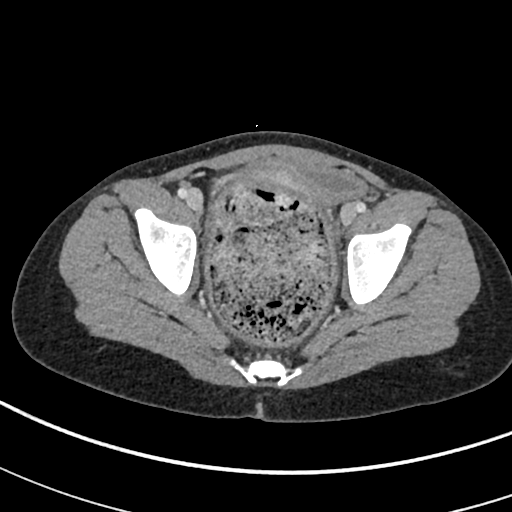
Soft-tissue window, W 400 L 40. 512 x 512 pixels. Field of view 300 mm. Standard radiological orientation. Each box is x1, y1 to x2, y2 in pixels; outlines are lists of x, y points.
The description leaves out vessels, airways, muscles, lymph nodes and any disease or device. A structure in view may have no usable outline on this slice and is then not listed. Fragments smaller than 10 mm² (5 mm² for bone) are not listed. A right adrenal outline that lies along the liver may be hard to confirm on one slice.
Axial CT, female, 10 years old, contrast given.
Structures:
[{"structure": "rectum", "location": ["outline [241, 175, 265, 178, 311, 196, 324, 209, 332, 229, 337, 260, 337, 286, 333, 301, 312, 332, 290, 347, 261, 348, 237, 340, 221, 326, 207, 300, 203, 281, 203, 246, 210, 203, 224, 183]"]},
{"structure": "urinary bladder", "location": ["outline [266, 157, 277, 157, 349, 172, 367, 183, 367, 193, 342, 202, 329, 201, 286, 169, 278, 166, 248, 166, 249, 163]"]},
{"structure": "bones", "location": ["outline [140, 208, 150, 210, 160, 220, 187, 226, 194, 233, 196, 251, 192, 274, 183, 293, 172, 292, 152, 271, 140, 239, 135, 216, 136, 211]", "outline [264, 360, 278, 362, 283, 366, 285, 370, 285, 375, 287, 377, 290, 376, 298, 368, 301, 372, 290, 378, 282, 385, 278, 384, 278, 382, 281, 379, 278, 375, 260, 377, 254, 374, 253, 377, 255, 379, 255, 382, 253, 383, 250, 382, 240, 370, 236, 368, 231, 362, 234, 361, 245, 372, 247, 372, 250, 365, 253, 362]", "outline [397, 223, 404, 224, 411, 230, 401, 259, 383, 290, 370, 301, 358, 304, 354, 301, 349, 288, 348, 246, 356, 235, 380, 233]"]},
{"structure": "skin surface", "location": ["outline [261, 130, 315, 136, 403, 168, 432, 184, 474, 220, 510, 265, 510, 369, 480, 389, 432, 405, 348, 421, 271, 423, 255, 419, 202, 419, 131, 403, 54, 373, 23, 350, 12, 324, 12, 300, 18, 276, 39, 237, 66, 207, 110, 174, 135, 162, 224, 136]"]}]